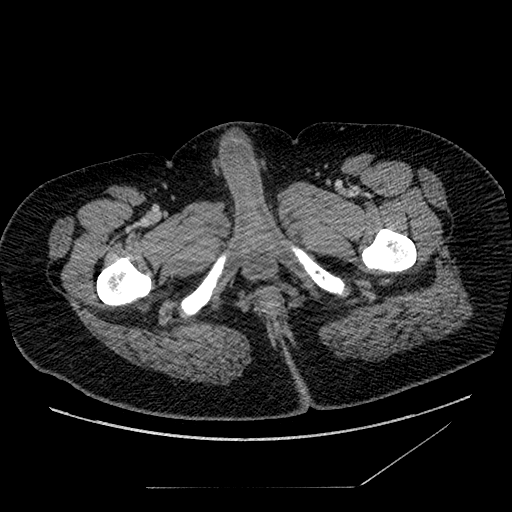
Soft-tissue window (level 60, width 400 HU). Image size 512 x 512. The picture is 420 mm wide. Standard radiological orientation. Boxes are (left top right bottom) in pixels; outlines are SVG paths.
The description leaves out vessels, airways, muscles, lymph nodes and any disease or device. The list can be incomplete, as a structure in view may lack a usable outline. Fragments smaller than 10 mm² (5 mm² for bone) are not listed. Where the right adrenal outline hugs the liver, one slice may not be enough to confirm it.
Axial CT image, 16 y, male, with intravenous and oral contrast.
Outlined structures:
Upper right femur: (97 258 151 305); area 12.0 cm²
Upper left femur: (362 228 416 272); area 11.6 cm²
Remaining bones: outline M222 257L224 259L223 266L221 272L216 279L215 285L208 300L194 313H187L182 306L183 301L200 286L216 262Z; outline M297 250L304 252L313 262L323 270L338 278L343 284L342 290L340 292L329 291L317 284L296 255Z
Body surface (skin): outline M227 122H258L290 134L320 122L401 124L442 136L475 157L499 184L510 221V290L499 332L489 354L458 371L372 403L327 411L314 409L294 417L257 421H188L144 415L92 399L35 369L16 344L1 291V232L20 203L37 187L57 176L131 154L149 152L169 156L201 132Z